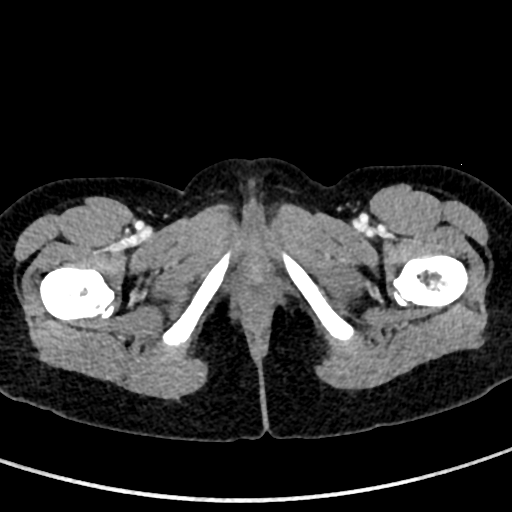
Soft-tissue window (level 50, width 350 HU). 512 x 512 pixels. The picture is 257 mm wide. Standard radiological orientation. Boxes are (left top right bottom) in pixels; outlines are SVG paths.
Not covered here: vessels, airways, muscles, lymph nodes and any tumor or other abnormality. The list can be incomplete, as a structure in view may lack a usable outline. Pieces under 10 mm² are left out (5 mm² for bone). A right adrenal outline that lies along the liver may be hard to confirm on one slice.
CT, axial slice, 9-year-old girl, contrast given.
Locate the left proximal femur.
Outline M436 256H449L458 260L465 267L466 283L461 293L453 301L444 305L400 304L394 295V281L401 273L405 263L412 259H428Z.
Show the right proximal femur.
Outline M60 268L98 272L114 296L110 314L107 317L88 316L62 319L50 313L42 300L40 285L49 272Z.
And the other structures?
Other bones: outline M225 256L228 258L227 266L221 282L200 314L189 336L184 341L176 345L168 344L164 340V335L187 309L210 271Z; outline M286 256L292 259L305 272L327 304L351 327L352 333L347 339H339L335 337L322 323L290 276L284 261Z
Skin surface: outline M255 157L285 160L322 181L335 180L367 166L442 165L466 172L509 198L510 383L444 413L358 435L333 439L261 438L220 444L168 443L134 437L76 423L1 396V209L34 188L56 180L137 177L177 185L215 162Z